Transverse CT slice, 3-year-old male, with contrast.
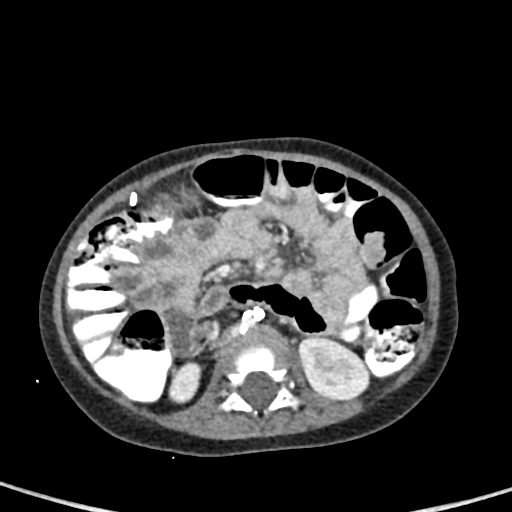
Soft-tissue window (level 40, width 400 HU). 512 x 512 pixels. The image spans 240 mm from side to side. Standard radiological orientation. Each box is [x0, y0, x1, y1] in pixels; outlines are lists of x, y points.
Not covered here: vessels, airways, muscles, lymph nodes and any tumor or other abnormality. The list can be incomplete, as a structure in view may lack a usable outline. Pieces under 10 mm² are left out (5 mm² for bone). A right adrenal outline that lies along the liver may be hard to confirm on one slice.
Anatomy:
The vertebral canal is at [242, 375, 276, 407]. The gallbladder is at [180, 188, 200, 209]. Duodenum: [212, 323, 239, 349]. Small bowel at outline 282,183 287,189 309,189 324,212 340,214 347,220 361,264 379,291 378,298 365,315 358,340 353,343 329,336 302,335 270,311 250,305 201,317 195,325 192,354 186,358 176,357 172,354 160,311 134,307 129,293 111,276 123,266 139,266 143,262 141,247 174,234 182,218 208,215 219,219 226,211 260,204 271,189 279,188. The large bowel is at outline 159,193 169,195 178,204 180,217 174,231 144,243 139,248 140,263 123,264 109,276 127,293 135,309 153,309 159,313 172,357 160,398 154,402 134,402 100,379 81,353 70,327 65,292 72,257 87,229 120,210 145,210; outline 229,153 269,155 337,168 377,188 398,206 417,236 428,274 425,330 420,346 407,366 394,375 377,377 365,360 364,326 368,312 380,297 381,272 364,266 349,219 342,213 324,209 310,188 289,188 282,179 278,186 271,187 263,199 254,204 225,206 212,201 191,181 190,170 200,161. Right kidney: [168, 362, 201, 404]. Left kidney: outline 309,338 322,338 337,342 355,354 367,368 368,386 357,396 346,400 332,399 316,391 308,382 299,354 300,343. Bone at [222, 393, 251, 411]; outline 256,348 265,348 271,353 273,356 272,369 285,370 285,373 282,378 280,380 276,380 266,371 253,370 248,372 240,383 233,384 229,377 229,374 236,374 239,372 236,363 238,358 247,351; [269, 388, 296, 410]. Body surface (skin): outline 274,137 312,138 354,152 404,186 433,218 453,259 458,304 455,339 442,372 426,395 398,420 368,435 332,445 228,457 192,457 141,447 114,437 93,422 73,401 54,373 42,342 40,290 46,267 59,240 101,187 146,158 191,145.